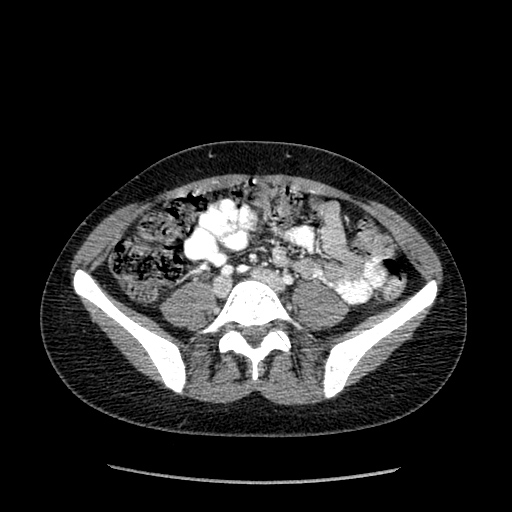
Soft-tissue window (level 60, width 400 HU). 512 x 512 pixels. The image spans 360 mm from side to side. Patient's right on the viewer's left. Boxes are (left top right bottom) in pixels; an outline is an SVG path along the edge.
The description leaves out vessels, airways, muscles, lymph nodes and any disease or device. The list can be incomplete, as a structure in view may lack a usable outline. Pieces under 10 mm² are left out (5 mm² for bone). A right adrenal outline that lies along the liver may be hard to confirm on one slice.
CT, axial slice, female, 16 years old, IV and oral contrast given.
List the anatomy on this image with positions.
- Large bowel: outline M198 191L207 192L211 201L197 217L194 230L183 242L186 267L182 277L152 303L132 301L108 267L111 250L135 230L147 212L174 196Z; outline M249 181L278 184L299 192L307 202L313 214V220L311 222L298 223L287 229H281L267 223L249 202L235 199L222 193L227 188Z; outline M360 217L373 220L384 233L393 239L404 265L406 283L400 295L392 302L387 303L382 294L390 276L383 261L380 258L372 257L358 251L352 243V227L355 219Z
- Small bowel: outline M222 198H228L238 205L247 204L257 218V229L251 233L246 248L238 251L223 246L221 248L226 257L224 264L216 267L206 261H193L186 255L184 245L198 228L199 218L215 201Z; (236 264 249 273); outline M311 200L337 201L348 245L363 258L378 260L387 271L382 285L367 302L350 305L325 283L272 264V250L275 247H282L287 256L293 259L303 260L308 257L302 247L283 239L275 231L288 232L304 225L320 229L322 224L312 208Z
- Bone: outline M78 270L85 272L122 313L151 332L169 340L177 347L185 373L181 391H175L164 383L157 368L152 364L153 362L148 353L123 326L76 292L73 280Z; outline M250 281L265 284L273 290L288 317L285 319H272L262 325H241L235 321H226L214 330L207 331V328L223 309L232 289L241 282Z; outline M231 330L239 333L246 343L254 349L258 348L261 345L264 338L269 333L280 330L286 335L289 340V348L286 351L278 348L270 350L259 361L257 365V377L254 379L252 377V363L247 356L231 349L226 351L220 350V339Z; outline M432 280L436 283V294L433 301L398 328L392 330L388 336L374 344L360 358L343 387L332 396L327 397L324 392L325 366L332 348L380 323Z
- Body surface (skin): outline M227 140L304 144L349 158L397 191L442 238L465 289L467 331L461 355L451 375L421 407L385 425L336 435L210 437L155 431L121 421L81 401L60 379L42 343L40 303L48 275L71 235L101 202L150 165L186 148Z